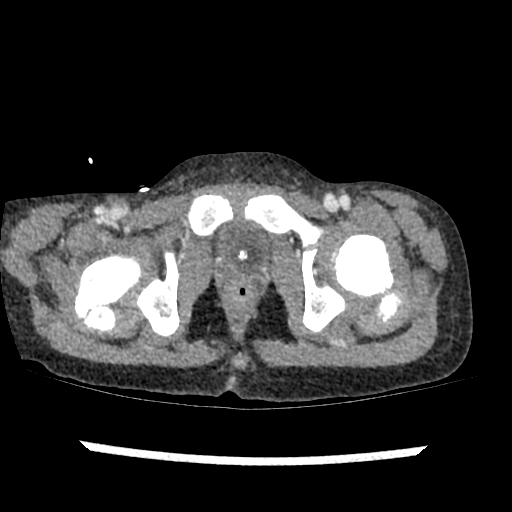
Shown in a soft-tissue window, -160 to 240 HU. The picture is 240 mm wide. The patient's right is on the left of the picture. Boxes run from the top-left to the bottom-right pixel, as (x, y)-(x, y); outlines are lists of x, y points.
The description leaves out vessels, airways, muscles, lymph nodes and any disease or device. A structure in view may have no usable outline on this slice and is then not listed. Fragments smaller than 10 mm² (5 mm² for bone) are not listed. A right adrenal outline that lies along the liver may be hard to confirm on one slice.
Axial CT, 6 y, girl, with intravenous contrast.
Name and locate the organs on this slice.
Urinary bladder at outline (235, 221) (253, 223) (264, 231) (269, 245) (269, 256) (263, 273) (250, 275) (233, 271) (221, 265) (215, 258) (214, 239) (217, 231) (225, 224); 5.5 cm². The rectum is at (222, 278)-(257, 316); 2.4 cm². The right proximal femur is at outline (113, 255) (128, 256) (135, 259) (140, 268) (140, 275) (135, 283) (119, 298) (104, 304) (113, 312) (114, 324) (110, 329) (101, 331) (88, 327) (84, 319) (76, 314) (75, 301) (83, 271) (92, 263); 7.0 cm². Left proximal femur: outline (355, 234) (374, 236) (384, 243) (393, 278) (392, 285) (384, 291) (363, 295) (349, 291) (339, 283) (335, 269) (336, 256) (342, 244); (379, 293)-(401, 320); 7.3 cm². Other bones: outline (167, 252) (173, 255) (178, 271) (176, 306) (179, 322) (174, 332) (169, 335) (161, 335) (153, 330) (149, 320) (136, 302) (142, 291) (155, 279) (162, 282) (166, 278) (165, 255); (188, 195)-(232, 235); outline (262, 195) (279, 196) (307, 222) (321, 230) (315, 243) (305, 246) (299, 233) (293, 229) (289, 229) (282, 233) (276, 233) (266, 229) (255, 220) (247, 218) (244, 209) (248, 204) (248, 201) (251, 198); outline (313, 249) (316, 250) (316, 253) (312, 262) (312, 270) (314, 271) (312, 275) (316, 286) (319, 288) (328, 286) (344, 300) (343, 310) (319, 331) (311, 330) (306, 327) (303, 322) (305, 291) (302, 274) (302, 258) (305, 251). Skin surface: outline (230, 152) (277, 154) (326, 180) (390, 183) (418, 192) (438, 204) (458, 231) (469, 274) (472, 331) (467, 352) (459, 366) (436, 381) (376, 397) (257, 402) (231, 396) (188, 398) (91, 385) (54, 374) (24, 355) (1, 302) (1, 212) (8, 205) (23, 198) (67, 193) (149, 192) (159, 187) (168, 173) (186, 160).